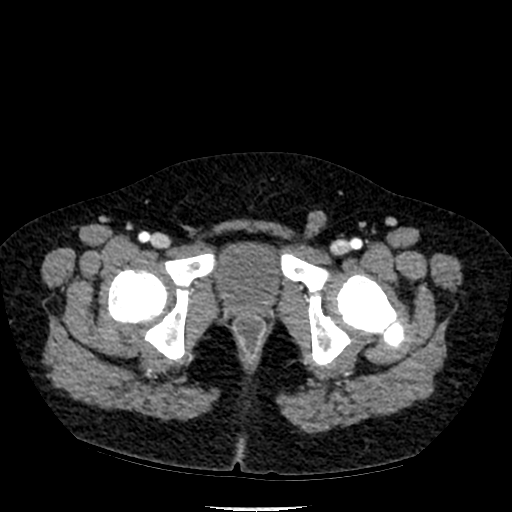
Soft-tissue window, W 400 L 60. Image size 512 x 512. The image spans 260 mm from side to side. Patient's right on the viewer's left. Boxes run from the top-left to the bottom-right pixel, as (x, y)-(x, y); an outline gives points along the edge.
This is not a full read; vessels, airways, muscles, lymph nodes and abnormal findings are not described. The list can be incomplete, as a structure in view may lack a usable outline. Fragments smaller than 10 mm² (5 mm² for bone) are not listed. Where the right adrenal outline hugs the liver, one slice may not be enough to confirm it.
Axial CT, 4 y, male, IV contrast given.
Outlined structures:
| Label | Position |
|---|---|
| Urinary bladder | outline (236, 242) (264, 243) (272, 246) (276, 251) (279, 288) (275, 302) (263, 312) (231, 313) (218, 295) (215, 279) (219, 253) (225, 245) |
| Rectum | outline (246, 314) (258, 316) (265, 323) (265, 331) (259, 342) (255, 356) (251, 362) (249, 362) (244, 355) (233, 328) (234, 320) (238, 316) |
| Gonad (testis) | (306, 210)-(326, 231) |
| Right proximal femur | outline (126, 270) (148, 272) (154, 275) (165, 288) (165, 304) (162, 310) (153, 318) (141, 322) (125, 322) (114, 318) (110, 313) (108, 296) (111, 284) (118, 274) |
| Left proximal femur | outline (355, 275) (363, 276) (376, 283) (394, 310) (395, 319) (401, 326) (404, 336) (396, 346) (388, 343) (384, 339) (382, 332) (359, 329) (344, 321) (343, 315) (338, 308) (337, 296) (347, 279) |
| Other bones | outline (177, 289) (186, 290) (188, 292) (188, 303) (183, 332) (184, 353) (177, 359) (170, 359) (147, 341) (145, 339) (145, 334) (148, 330) (158, 324) (175, 307); outline (208, 253) (213, 256) (213, 266) (211, 270) (205, 275) (195, 277) (187, 286) (177, 285) (165, 268) (165, 263) (168, 261); outline (284, 254) (291, 254) (309, 264) (326, 271) (328, 275) (322, 287) (314, 292) (311, 292) (302, 281) (295, 281) (287, 277) (284, 274) (281, 265) (281, 258); outline (316, 294) (320, 297) (322, 313) (325, 316) (328, 316) (350, 340) (349, 343) (326, 364) (316, 363) (311, 355) (312, 342) (308, 308) (310, 304) (310, 297) |
| Skin surface | outline (239, 152) (289, 152) (327, 160) (396, 193) (464, 216) (510, 250) (510, 300) (489, 358) (453, 417) (413, 455) (377, 467) (319, 475) (266, 475) (174, 467) (115, 453) (84, 441) (64, 424) (37, 387) (22, 358) (1, 300) (1, 240) (43, 214) (116, 190) (173, 164) |